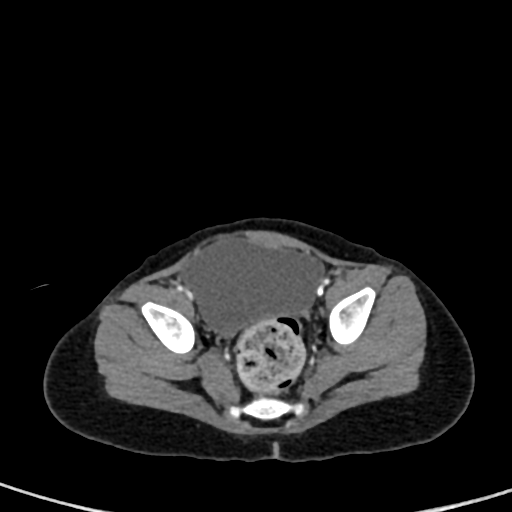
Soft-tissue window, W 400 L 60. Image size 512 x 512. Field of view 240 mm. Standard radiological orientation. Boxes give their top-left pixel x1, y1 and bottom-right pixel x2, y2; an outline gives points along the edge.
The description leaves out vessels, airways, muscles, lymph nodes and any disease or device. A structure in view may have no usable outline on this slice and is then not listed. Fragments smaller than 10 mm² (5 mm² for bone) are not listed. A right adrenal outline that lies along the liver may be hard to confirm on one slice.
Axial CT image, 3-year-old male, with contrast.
Structures:
| Structure | Location |
|---|---|
| Bladder | outline [229, 238, 243, 238, 268, 247, 301, 252, 320, 261, 324, 274, 309, 309, 300, 314, 259, 319, 231, 334, 210, 327, 193, 292, 183, 283, 182, 272, 199, 251] |
| Rectum | outline [285, 316, 297, 319, 303, 326, 301, 336, 306, 347, 303, 369, 288, 390, 281, 395, 249, 391, 236, 371, 233, 348, 238, 337, 252, 324] |
| Bone | outline [148, 302, 176, 311, 190, 323, 194, 333, 194, 341, 188, 351, 183, 353, 172, 351, 161, 341, 142, 313, 142, 307]; x1=230 y1=408 x2=239 y2=416; outline [261, 399, 275, 400, 287, 404, 289, 406, 297, 406, 300, 404, 302, 406, 302, 410, 300, 413, 296, 413, 295, 410, 292, 408, 275, 417, 267, 418, 258, 417, 249, 414, 243, 410, 250, 404]; outline [366, 287, 370, 288, 375, 295, 365, 325, 360, 334, 353, 341, 347, 344, 341, 344, 333, 337, 330, 330, 330, 314, 334, 307, 343, 299] |
| Body surface (skin) | outline [252, 217, 296, 220, 333, 232, 401, 263, 435, 293, 461, 329, 474, 367, 473, 390, 467, 407, 449, 429, 426, 443, 386, 453, 307, 463, 226, 463, 143, 455, 117, 449, 74, 433, 54, 416, 44, 394, 44, 373, 50, 354, 64, 333, 120, 280, 158, 250, 200, 229] |